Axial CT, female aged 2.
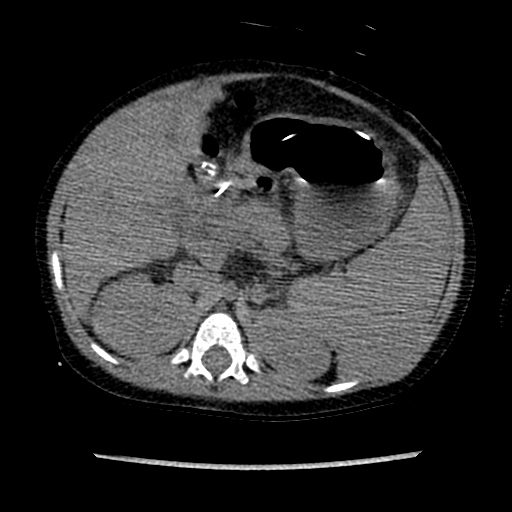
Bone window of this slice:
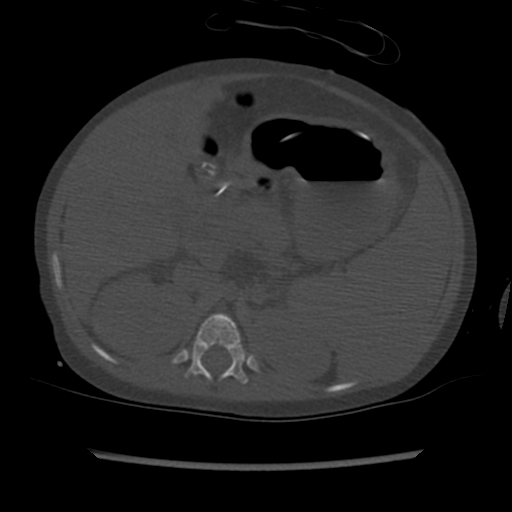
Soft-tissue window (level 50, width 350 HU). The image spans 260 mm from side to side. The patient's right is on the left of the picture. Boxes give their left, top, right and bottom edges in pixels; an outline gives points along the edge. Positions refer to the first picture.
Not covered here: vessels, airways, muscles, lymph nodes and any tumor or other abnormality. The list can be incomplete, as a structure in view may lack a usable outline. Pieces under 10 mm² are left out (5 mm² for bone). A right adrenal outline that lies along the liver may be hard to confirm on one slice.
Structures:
| Organ or tissue | Where |
|---|---|
| Liver | outline (207, 79) (221, 82) (221, 96) (203, 118) (189, 162) (188, 175) (198, 187) (192, 193) (177, 194) (170, 200) (170, 221) (176, 236) (175, 252) (168, 260) (107, 276) (92, 295) (89, 322) (85, 325) (71, 302) (64, 270) (63, 238) (70, 168) (93, 131) (111, 115) (150, 96) (188, 90) |
| Right kidney | outline (133, 271) (149, 274) (156, 284) (178, 286) (193, 302) (187, 331) (179, 344) (169, 351) (128, 355) (107, 345) (93, 329) (92, 305) (100, 289) (112, 278) |
| Duodenum | outline (221, 178) (239, 191) (241, 196) (230, 207) (226, 216) (232, 245) (221, 265) (217, 269) (210, 270) (180, 246) (172, 215) (172, 202) (179, 196) (192, 196) |
| Spinal canal | left=203, top=347, right=230, bottom=373 |
| Stomach | outline (273, 111) (309, 113) (358, 122) (374, 130) (387, 143) (396, 162) (399, 197) (395, 217) (383, 237) (333, 262) (306, 261) (298, 252) (294, 239) (292, 179) (286, 174) (259, 173) (245, 190) (227, 181) (225, 172) (246, 132) (258, 118) |
| Pancreas | left=229, top=200, right=289, bottom=251 |
| Left kidney | outline (265, 307) (277, 307) (289, 311) (327, 344) (331, 360) (323, 375) (307, 382) (297, 381) (281, 374) (265, 360) (258, 347) (253, 327) (255, 312) |
| Spleen | outline (422, 159) (437, 175) (449, 206) (453, 228) (451, 261) (439, 301) (424, 330) (396, 360) (370, 375) (339, 379) (338, 355) (334, 345) (290, 310) (286, 304) (288, 286) (294, 279) (310, 274) (328, 272) (336, 277) (349, 261) (389, 236) (414, 197) |
| Bones | left=53, top=254, right=61, bottom=286; outline (93, 344) (115, 360) (115, 362) (107, 360) (101, 356) (92, 347); left=172, top=349, right=188, bottom=363; outline (219, 313) (231, 319) (239, 334) (239, 343) (244, 353) (244, 359) (240, 367) (247, 379) (244, 383) (233, 375) (221, 378) (221, 375) (232, 363) (232, 355) (222, 344) (217, 343) (205, 349) (200, 357) (201, 364) (211, 376) (210, 379) (202, 373) (190, 373) (187, 377) (184, 375) (192, 365) (194, 343) (202, 324) (210, 316); left=246, top=355, right=257, bottom=370; left=327, top=382, right=354, bottom=391 |
| Skin surface | outline (239, 58) (319, 68) (377, 92) (412, 113) (432, 133) (459, 179) (475, 237) (475, 275) (469, 302) (451, 343) (440, 359) (416, 383) (393, 397) (350, 409) (294, 417) (261, 417) (158, 405) (125, 399) (97, 388) (67, 363) (58, 347) (41, 294) (35, 250) (38, 202) (57, 159) (99, 111) (128, 90) (180, 66) |